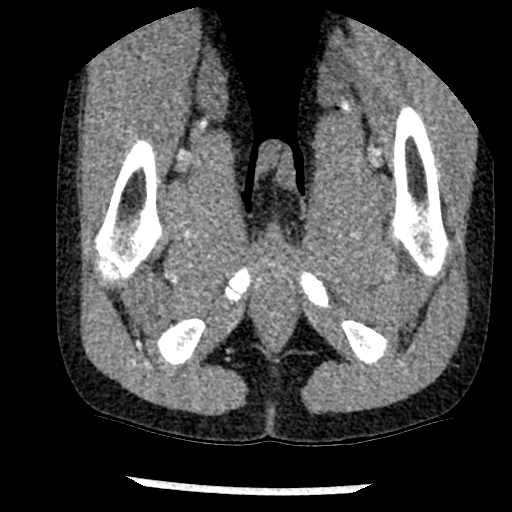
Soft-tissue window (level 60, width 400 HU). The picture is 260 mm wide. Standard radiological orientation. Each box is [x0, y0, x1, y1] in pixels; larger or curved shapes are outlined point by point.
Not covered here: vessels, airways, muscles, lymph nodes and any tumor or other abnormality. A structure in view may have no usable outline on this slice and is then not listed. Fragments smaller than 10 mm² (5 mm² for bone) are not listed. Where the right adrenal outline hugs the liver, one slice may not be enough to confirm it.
Pediatric CT, axial slice, 8-year-old male, contrast-enhanced.
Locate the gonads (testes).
Outline 268,140 277,140 281,144 279,161 277,165 270,171 266,173 259,173 257,170 258,152 262,143; outline 286,148 289,148 291,151 294,171 294,183 290,188 283,188 279,185 276,180 282,156; 3.1 cm².
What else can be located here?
Rectum: outline 269,301 282,302 286,304 289,308 290,315 287,327 282,333 278,335 269,334 264,329 260,320 260,308 264,303; 2.2 cm²
Right proximal femur: outline 140,142 147,144 152,156 155,213 161,230 152,248 128,276 111,279 99,267 100,255 95,239 108,213 124,164; 14.5 cm²
Left proximal femur: outline 406,107 419,118 429,143 441,222 448,239 445,257 433,275 423,272 393,228 396,213 395,136 398,119; 15.9 cm²
Other bones: outline 192,318 201,320 204,323 204,329 191,355 183,362 177,364 172,364 166,361 160,352 157,343 158,340 171,327 184,320; outline 244,268 247,270 249,275 249,284 245,290 240,294 237,300 230,299 226,295 225,291 226,288 230,286 229,281 238,271; outline 304,272 310,273 321,282 327,296 326,306 318,305 308,298 300,283 301,276; outline 346,320 353,320 355,322 358,322 375,331 386,340 386,346 383,351 383,354 374,362 367,363 361,360 352,349 341,325
Skin surface: outline 202,7 214,11 221,21 245,88 255,131 264,139 286,141 294,135 302,78 310,49 321,22 333,15 363,24 415,56 450,90 476,127 491,159 494,179 495,222 489,320 483,354 471,384 460,400 437,419 384,437 353,439 330,445 301,446 272,441 221,445 178,439 121,423 93,409 75,389 62,359 56,324 56,182 61,122 68,88 89,62 122,38 162,18